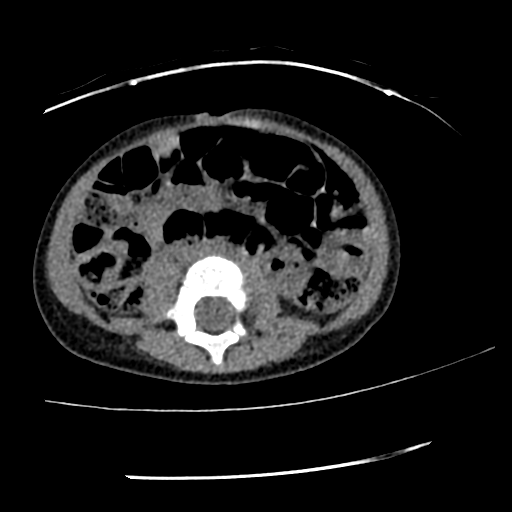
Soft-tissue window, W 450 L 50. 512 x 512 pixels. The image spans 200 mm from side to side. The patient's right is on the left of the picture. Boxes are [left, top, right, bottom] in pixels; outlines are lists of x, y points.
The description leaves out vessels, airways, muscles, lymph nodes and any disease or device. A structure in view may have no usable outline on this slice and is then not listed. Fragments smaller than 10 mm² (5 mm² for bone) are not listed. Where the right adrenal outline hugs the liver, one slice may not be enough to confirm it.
Axial CT image, boy under 2 years old.
Outlined structures:
| Organ or tissue | Where |
|---|---|
| Small intestine | outline 213,122 285,132 309,140 332,155 357,183 369,212 372,240 365,269 338,275 316,265 308,272 299,292 283,299 262,267 252,257 229,245 202,243 172,253 157,254 151,239 127,223 120,223 110,230 108,245 95,247 71,260 69,258 72,219 88,185 106,162 148,138 |
| Large intestine | outline 124,225 148,238 152,254 145,271 141,310 130,315 115,315 97,308 88,299 77,281 72,264 96,249 107,248 112,242 111,234 114,228; [292, 267, 363, 314] |
| Bones | outline 208,256 219,256 238,267 244,277 242,287 247,298 245,307 241,310 236,309 226,296 221,295 205,295 194,305 193,314 197,331 213,336 228,330 233,331 236,317 245,331 237,341 225,348 221,362 218,364 213,361 207,349 187,341 180,335 176,321 167,315 178,300 189,268 |
| Skin surface | outline 251,108 292,116 328,134 354,152 381,183 393,209 400,249 395,289 383,314 358,341 318,365 273,379 237,385 194,385 138,375 95,363 67,349 52,334 38,307 34,293 34,256 50,207 68,179 115,138 148,120 164,116 216,117 |